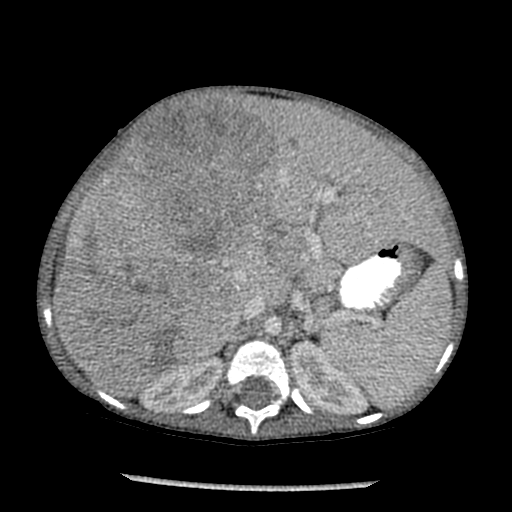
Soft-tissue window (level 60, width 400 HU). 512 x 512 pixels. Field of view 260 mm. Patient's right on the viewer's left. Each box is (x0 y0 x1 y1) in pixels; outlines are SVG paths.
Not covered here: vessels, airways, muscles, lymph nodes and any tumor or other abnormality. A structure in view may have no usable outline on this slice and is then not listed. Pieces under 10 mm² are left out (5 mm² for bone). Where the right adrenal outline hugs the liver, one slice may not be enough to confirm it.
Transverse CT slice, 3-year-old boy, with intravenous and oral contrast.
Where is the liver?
Outline M211 91L310 104L363 128L385 142L416 171L427 188L445 232L452 273L450 275L436 256L421 247L398 237L389 238L362 258L344 266L321 289L299 291L255 311L213 353L133 393L120 395L101 387L82 370L58 330L53 295L67 240L87 192L145 117L179 96Z.
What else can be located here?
Right kidney: outline M211 355L221 360L223 371L215 387L205 397L189 406L169 411L150 409L141 403L140 395L146 389L174 371Z
Spinal canal: (240 377 273 408)
Left kidney: outline M301 341L316 344L323 354L359 387L367 401V406L363 411L343 415L331 413L312 403L302 393L294 379L290 365L291 349Z
Spleen: outline M434 263L446 272L452 293V322L447 341L435 365L417 389L395 407L383 409L334 361L318 337L322 331L334 326L379 328Z
Stomach: outline M393 242L408 244L422 254L423 264L417 279L399 297L379 311L364 313L345 308L338 299V287L344 271L368 258L381 246Z
Bones: (45 311 49 322); outline M100 392L113 398L122 404L123 407L120 408L110 403L100 395Z; (185 401 208 413); outline M254 341L263 342L272 346L278 352L279 357L284 364L283 366L287 374V385L289 388V393L284 397L276 383L266 375H255L252 373L235 383L230 382L228 371L235 355L242 346Z; outline M242 405L254 411L261 410L268 405H276L278 408L277 412L274 415L266 416L263 418L259 422L255 432L253 433L250 421L246 417L236 414V410Z; (291 389 310 412); (358 413 381 423); outline M449 345L452 346V349L446 361L437 371L436 368L446 348Z; (454 260 462 278)
Skin surface: outline M225 85L292 90L355 110L405 141L424 160L443 189L465 254V324L457 350L442 377L429 394L404 415L359 431L292 439L249 441L185 433L112 413L77 390L53 362L40 331L36 287L46 237L68 192L112 137L147 107L184 90Z